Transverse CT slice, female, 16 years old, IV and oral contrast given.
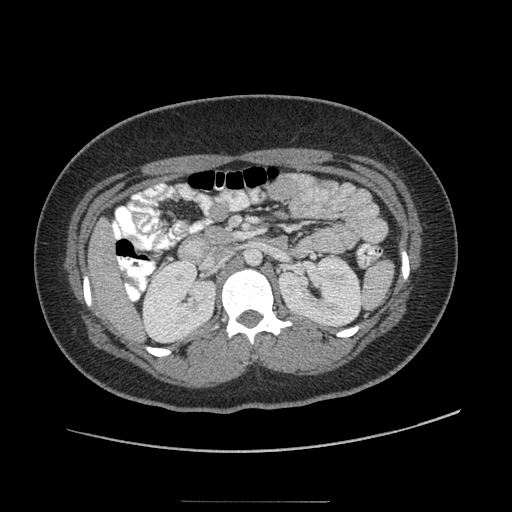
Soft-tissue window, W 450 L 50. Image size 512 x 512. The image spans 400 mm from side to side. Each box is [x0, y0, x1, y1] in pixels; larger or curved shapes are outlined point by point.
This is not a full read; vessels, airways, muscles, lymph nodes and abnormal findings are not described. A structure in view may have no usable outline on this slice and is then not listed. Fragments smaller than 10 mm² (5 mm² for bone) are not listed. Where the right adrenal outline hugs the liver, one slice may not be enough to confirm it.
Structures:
- Spinal canal: [239, 311, 260, 326]
- Liver: outline 101,216 107,219 113,233 119,276 126,295 141,322 145,334 142,342 131,340 113,326 98,303 93,290 88,264 88,246 96,223
- Spleen: [362, 261, 394, 310]
- Pancreas: [204, 226, 232, 244]
- Duodenum: [178, 235, 208, 262]; [266, 236, 287, 248]
- Small intestine: outline 286,173 310,174 340,183 350,182 366,189 379,209 379,217 388,225 387,235 379,242 362,240 343,253 313,251 298,258 290,250 300,239 338,220 279,219 274,212 285,211 286,206 272,199 234,211 160,251 140,249 127,235 115,234 112,220 116,208 149,186 184,183 194,192 216,196 223,192 257,190
- Large intestine: [116, 238, 156, 301]; [187, 164, 279, 190]; [356, 243, 382, 268]
- Right kidney: outline 175,261 189,262 195,267 193,284 195,286 209,280 214,284 214,305 210,318 201,326 177,340 163,343 147,333 143,322 143,304 153,278 162,268
- Left kidney: outline 327,257 343,260 356,276 359,285 359,311 353,320 340,326 321,325 291,310 286,305 279,286 279,277 289,272 305,286 316,288 319,283 317,265
- Bones: [83, 277, 91, 304]; [147, 347, 170, 356]; outline 246,269 254,270 266,279 273,297 271,310 279,320 291,323 281,328 277,334 265,330 259,331 254,335 252,342 244,333 238,332 231,336 228,334 227,325 230,318 222,302 222,290 227,279 236,272 with a hole 244,311 251,313 258,311 264,317 257,325 247,327 235,320; [337, 326, 358, 337]; [402, 252, 409, 277]
- Skin surface: outline 241,94 304,96 344,104 381,120 418,150 441,183 455,222 457,266 445,309 427,340 404,366 383,381 343,397 283,409 207,413 173,411 111,393 87,378 69,361 44,318 34,277 34,243 46,198 73,156 111,126 161,106